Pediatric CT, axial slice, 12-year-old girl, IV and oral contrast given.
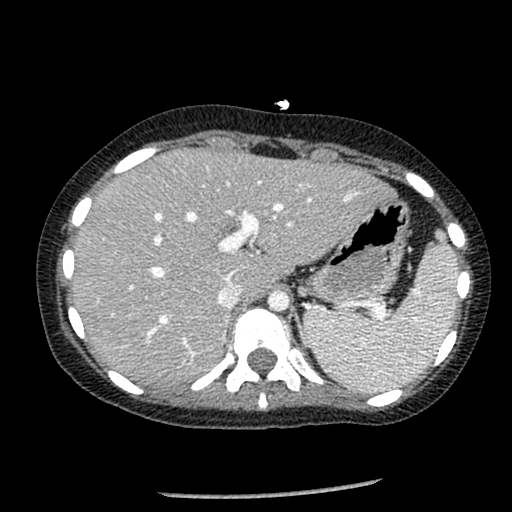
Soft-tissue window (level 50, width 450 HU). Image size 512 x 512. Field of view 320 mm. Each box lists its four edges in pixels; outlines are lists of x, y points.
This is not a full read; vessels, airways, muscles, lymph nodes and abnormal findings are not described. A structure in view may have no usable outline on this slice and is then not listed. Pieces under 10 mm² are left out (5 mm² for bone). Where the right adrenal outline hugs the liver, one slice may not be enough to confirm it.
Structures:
| Label | Position |
|---|---|
| Spinal canal | left=247, top=347, right=278, bottom=374 |
| Liver | outline (188, 146) (238, 150) (279, 160) (341, 163) (376, 176) (391, 186) (398, 197) (372, 206) (328, 250) (307, 264) (296, 265) (264, 294) (235, 303) (225, 330) (221, 359) (211, 371) (180, 387) (148, 388) (110, 368) (87, 340) (73, 301) (75, 245) (92, 204) (115, 177) (152, 156) |
| Spleen | outline (437, 227) (443, 229) (453, 247) (458, 262) (458, 279) (456, 313) (431, 363) (419, 377) (403, 387) (360, 394) (339, 386) (326, 374) (308, 346) (303, 333) (304, 312) (307, 309) (354, 311) (377, 322) (387, 321) (408, 295) (422, 253) (434, 240) (433, 232) |
| Stomach | outline (395, 199) (407, 203) (411, 217) (403, 260) (392, 288) (382, 295) (350, 299) (339, 304) (311, 296) (304, 287) (306, 279) (323, 265) (369, 210) |
| Left adrenal gland | outline (294, 312) (297, 314) (299, 318) (301, 333) (305, 343) (305, 347) (303, 346) (301, 341) (299, 330) (294, 317) |
| Skeleton | left=62, top=250, right=74, bottom=278; outline (71, 307) (73, 307) (79, 315) (84, 335) (82, 338) (76, 333) (70, 322) (68, 310); outline (87, 197) (91, 200) (91, 205) (83, 221) (77, 226) (71, 220) (73, 211) (76, 206) (84, 198); outline (110, 370) (126, 378) (142, 390) (142, 392) (134, 394) (115, 384) (108, 374); outline (145, 148) (154, 148) (155, 151) (149, 157) (129, 169) (117, 173) (114, 171) (116, 166) (124, 158) (138, 150) (142, 150); outline (228, 352) (234, 357) (233, 362) (229, 364) (216, 378) (205, 387) (199, 390) (192, 389) (191, 386) (197, 380) (212, 371) (221, 362); outline (256, 308) (276, 316) (287, 327) (289, 348) (291, 350) (295, 348) (301, 353) (306, 363) (323, 381) (322, 383) (309, 380) (296, 369) (300, 379) (297, 391) (290, 389) (282, 379) (269, 380) (267, 375) (276, 364) (277, 356) (270, 349) (259, 346) (246, 358) (247, 364) (259, 378) (256, 381) (242, 382) (236, 391) (228, 390) (226, 386) (228, 375) (238, 361) (238, 355) (233, 348) (235, 324) (242, 314); left=258, top=393, right=267, bottom=407; outline (395, 389) (400, 390) (401, 394) (397, 399) (388, 404) (382, 406) (374, 406) (367, 402) (374, 396); outline (408, 173) (414, 174) (421, 178) (431, 188) (433, 195) (429, 197) (418, 191) (407, 180) (406, 175); outline (451, 331) (455, 332) (455, 341) (447, 355) (438, 364) (435, 365) (434, 364) (438, 354) (437, 353) (446, 336); left=448, top=223, right=464, bottom=247; left=457, top=272, right=470, bottom=297 |
| Outer skin contour | outline (199, 104) (224, 104) (257, 110) (285, 107) (300, 114) (335, 115) (373, 124) (420, 152) (465, 198) (481, 226) (487, 245) (491, 269) (489, 304) (469, 358) (449, 388) (432, 404) (411, 417) (383, 425) (332, 423) (266, 429) (194, 429) (146, 419) (106, 403) (82, 388) (60, 366) (46, 339) (36, 290) (38, 243) (54, 201) (72, 176) (125, 130) (160, 112) |